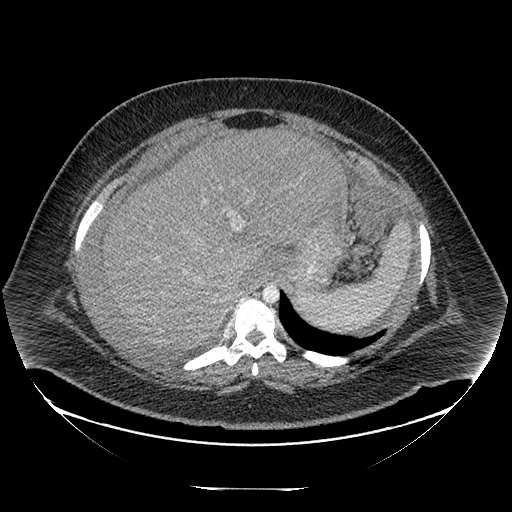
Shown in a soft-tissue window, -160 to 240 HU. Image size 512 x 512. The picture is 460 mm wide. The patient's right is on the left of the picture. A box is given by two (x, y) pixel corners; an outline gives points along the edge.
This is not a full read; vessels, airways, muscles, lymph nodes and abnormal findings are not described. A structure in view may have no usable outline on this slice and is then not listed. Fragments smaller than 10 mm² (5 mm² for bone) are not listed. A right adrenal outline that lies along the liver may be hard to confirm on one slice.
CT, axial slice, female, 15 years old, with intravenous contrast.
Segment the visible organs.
| Organ or tissue | Where |
|---|---|
| Liver | outline (263, 129) (297, 132) (318, 143) (328, 153) (334, 174) (332, 203) (305, 234) (279, 275) (258, 289) (235, 297) (221, 326) (207, 341) (176, 352) (151, 347) (126, 321) (106, 283) (102, 242) (110, 221) (138, 186) (166, 171) (203, 141) (222, 133); about 273.6 cm² on this slice |
| Spinal canal | outline (254, 330) (259, 331) (264, 335) (263, 340) (258, 344) (253, 344) (246, 338) (247, 334) |
| Left lung | outline (283, 295) (287, 298) (292, 309) (301, 320) (321, 332) (337, 336) (347, 336) (357, 340) (372, 337) (374, 337) (374, 339) (363, 347) (359, 347) (353, 351) (340, 355) (323, 353) (303, 347) (291, 337) (281, 321) (279, 310) (281, 306) (281, 297); about 15.3 cm² on this slice |
| Stomach | outline (331, 206) (339, 237) (339, 254) (327, 284) (321, 289) (287, 287) (281, 279) (284, 271) (307, 236); about 22.6 cm² on this slice |
| Spleen | outline (403, 218) (408, 220) (412, 231) (410, 262) (386, 309) (369, 325) (351, 333) (335, 333) (309, 323) (295, 307) (291, 297) (293, 291) (309, 290) (330, 295) (342, 286) (365, 284) (378, 269) (394, 225); about 44.1 cm² on this slice |
| Skeleton | outline (95, 202) (97, 202) (101, 206) (101, 209) (91, 222) (79, 247) (77, 248) (76, 237) (79, 226) (85, 214); outline (243, 300) (257, 300) (273, 312) (274, 338) (284, 347) (283, 360) (279, 361) (271, 352) (266, 351) (259, 357) (244, 353) (231, 365) (220, 359) (195, 369) (185, 368) (188, 362) (213, 348) (224, 346) (228, 350) (231, 349) (236, 338) (235, 315); (252, 364)-(258, 374); outline (307, 352) (315, 352) (325, 356) (343, 358) (345, 361) (339, 365) (325, 366) (315, 363) (306, 358) (305, 354); outline (421, 226) (425, 228) (430, 243) (430, 259) (426, 274) (421, 279) |
| Outer skin contour | outline (237, 76) (310, 80) (342, 88) (388, 113) (425, 150) (458, 200) (506, 292) (506, 308) (494, 349) (472, 383) (427, 387) (378, 411) (336, 423) (299, 429) (237, 431) (192, 427) (138, 415) (100, 401) (24, 363) (9, 323) (2, 296) (3, 286) (44, 195) (72, 150) (106, 113) (138, 94) (175, 82) |